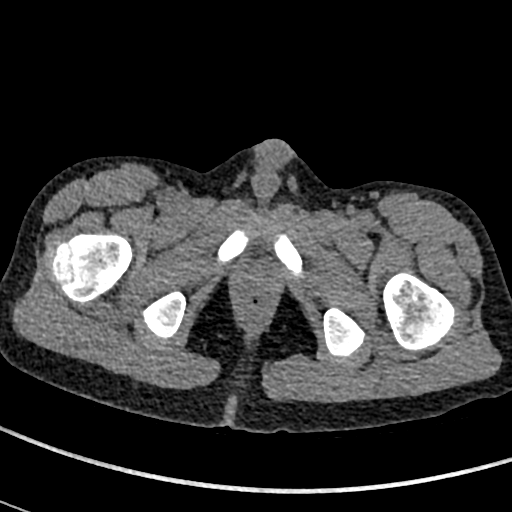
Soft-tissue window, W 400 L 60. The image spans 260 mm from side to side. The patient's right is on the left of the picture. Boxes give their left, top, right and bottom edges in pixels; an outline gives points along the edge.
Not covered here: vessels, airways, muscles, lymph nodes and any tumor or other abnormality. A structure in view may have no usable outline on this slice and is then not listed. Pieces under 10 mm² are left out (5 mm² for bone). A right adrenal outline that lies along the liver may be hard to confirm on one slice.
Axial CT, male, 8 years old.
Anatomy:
The rectum is at outline (247, 287) (262, 288) (268, 290) (271, 293) (271, 307) (267, 315) (260, 322) (247, 321) (242, 317) (240, 313) (240, 293) (244, 288). Prostate: outline (256, 255) (268, 256) (275, 262) (278, 269) (278, 273) (276, 280) (271, 285) (263, 287) (249, 286) (243, 282) (241, 278) (242, 267) (249, 257). The right proximal femur is at outline (80, 233) (118, 235) (126, 239) (132, 249) (131, 262) (118, 281) (97, 297) (83, 302) (73, 300) (63, 291) (56, 280) (51, 263) (58, 245) (70, 236). Left proximal femur at outline (401, 272) (407, 272) (434, 287) (454, 308) (454, 320) (448, 333) (425, 349) (410, 351) (401, 347) (386, 317) (382, 291) (386, 282). Other bones: outline (176, 291) (179, 292) (185, 299) (185, 307) (181, 321) (175, 332) (170, 336) (159, 336) (148, 327) (144, 320) (143, 312) (154, 302); outline (236, 230) (243, 232) (247, 238) (246, 244) (237, 255) (226, 261) (222, 261) (218, 255) (220, 246); outline (281, 235) (286, 236) (297, 251) (301, 259) (301, 270) (297, 274) (295, 274) (289, 269) (276, 253) (274, 245); outline (331, 308) (336, 308) (345, 314) (359, 327) (364, 334) (362, 342) (351, 353) (345, 356) (331, 353) (326, 345) (323, 322) (325, 313). The skin surface is at outline (267, 140) (287, 144) (329, 184) (344, 187) (373, 181) (410, 183) (452, 194) (473, 210) (483, 224) (510, 283) (510, 393) (476, 401) (437, 417) (384, 427) (322, 433) (251, 433) (176, 424) (125, 412) (58, 389) (1, 360) (1, 271) (10, 259) (30, 204) (54, 176) (73, 164) (102, 156) (151, 157) (205, 169).